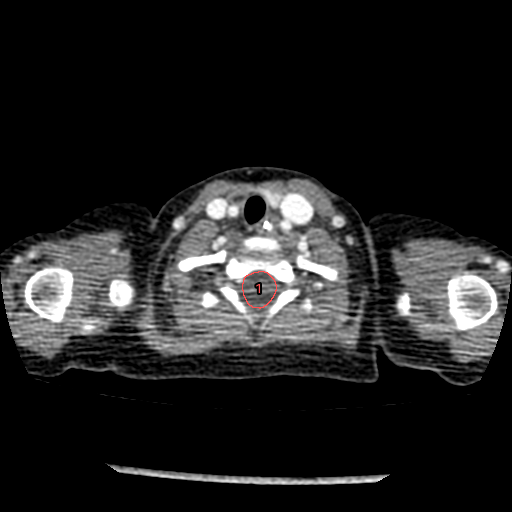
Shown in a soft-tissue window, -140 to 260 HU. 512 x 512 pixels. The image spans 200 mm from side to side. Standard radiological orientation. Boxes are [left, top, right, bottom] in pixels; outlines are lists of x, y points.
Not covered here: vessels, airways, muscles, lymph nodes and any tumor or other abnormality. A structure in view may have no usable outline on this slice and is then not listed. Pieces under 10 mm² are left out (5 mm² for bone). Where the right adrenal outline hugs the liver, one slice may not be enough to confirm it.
Axial CT, 2 y, girl, with intravenous and oral contrast.
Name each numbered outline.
1: spinal canal
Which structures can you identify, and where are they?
Spinal canal: [242, 271, 276, 308]
Esophagus: [262, 220, 274, 232]
Skeleton: [25, 268, 73, 321]; [109, 280, 130, 306]; [179, 250, 226, 271]; [202, 293, 217, 307]; [221, 286, 244, 311]; outline 233,258 238,262 248,260 253,262 268,262 272,265 282,260 286,261 291,266 293,278 288,282 281,281 264,269 253,269 242,277 240,281 238,281 237,278 231,277 226,272 226,267 230,260; [245, 236, 277, 249]; [270, 289, 297, 313]; [297, 257, 336, 280]; [305, 300, 310, 308]; [398, 294, 410, 313]; [448, 274, 497, 329]
Outer skin contour: outline 248,166 271,166 301,172 366,212 399,212 429,218 509,251 511,272 506,306 510,311 482,371 465,383 452,383 406,367 389,367 363,381 318,377 149,380 94,371 73,371 44,377 28,367 1,311 1,307 5,307 0,272 2,247 62,226 108,204 133,202 147,206 155,213 181,190 219,172